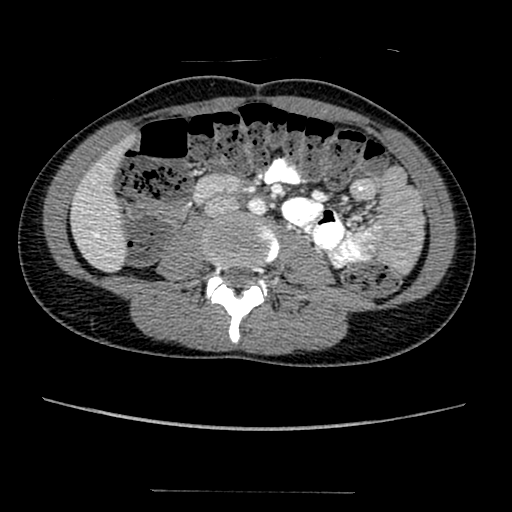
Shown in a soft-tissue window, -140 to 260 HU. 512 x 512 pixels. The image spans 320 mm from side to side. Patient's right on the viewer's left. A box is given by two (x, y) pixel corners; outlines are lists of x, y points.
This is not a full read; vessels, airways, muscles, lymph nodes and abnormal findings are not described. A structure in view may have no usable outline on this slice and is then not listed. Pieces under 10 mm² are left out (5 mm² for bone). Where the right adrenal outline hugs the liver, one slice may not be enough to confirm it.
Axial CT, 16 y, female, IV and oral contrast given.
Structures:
Liver: outline (132, 133) (134, 138) (122, 154) (111, 180) (126, 242) (125, 254) (117, 270) (104, 271) (90, 264) (76, 243) (71, 227) (71, 203) (79, 182) (88, 170) (117, 142); about 19.4 cm² on this slice. Duodenum: (193, 173)-(243, 206); about 4.2 cm² on this slice. Small intestine: outline (275, 157) (282, 158) (294, 169) (301, 178) (301, 181) (298, 183) (275, 181) (268, 184) (264, 180) (263, 181) (259, 179) (258, 177) (263, 173) (270, 162); outline (393, 166) (401, 166) (405, 170) (407, 183) (417, 190) (424, 216) (423, 244) (406, 276) (379, 259) (361, 259) (334, 267) (311, 238) (281, 212) (284, 201) (302, 196) (334, 208) (348, 221) (356, 220) (366, 213) (368, 202) (352, 197) (348, 186) (350, 181) (358, 174) (377, 177); about 38.1 cm² on this slice. The large intestine is at outline (246, 102) (262, 102) (359, 130) (384, 146) (389, 164) (376, 175) (355, 172) (340, 189) (331, 189) (322, 180) (305, 179) (280, 155) (274, 155) (261, 171) (250, 174) (199, 169) (185, 213) (161, 255) (146, 266) (129, 265) (126, 261) (127, 237) (114, 189) (114, 177) (142, 126) (155, 119) (224, 110); (340, 261)-(402, 296); about 84.7 cm² on this slice. The skeleton is at outline (215, 276) (219, 277) (237, 298) (240, 298) (250, 287) (258, 286) (261, 282) (264, 284) (265, 294) (263, 300) (254, 306) (240, 320) (238, 326) (239, 337) (236, 341) (233, 341) (229, 334) (231, 316) (221, 304) (214, 303) (207, 294) (208, 281); (262, 232)-(268, 238); (267, 243)-(278, 260). Outer skin contour: outline (202, 74) (230, 76) (250, 82) (306, 78) (335, 84) (386, 109) (431, 146) (459, 184) (469, 206) (475, 232) (475, 259) (469, 285) (453, 315) (434, 335) (400, 355) (381, 361) (343, 367) (295, 367) (247, 359) (166, 357) (118, 349) (73, 332) (43, 309) (26, 284) (18, 255) (21, 211) (42, 168) (76, 133) (114, 108) (165, 82).